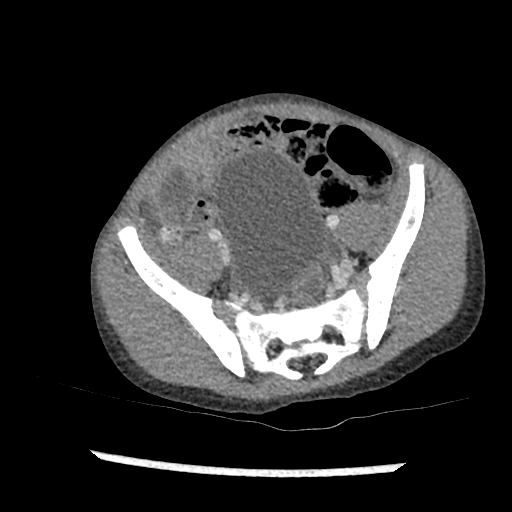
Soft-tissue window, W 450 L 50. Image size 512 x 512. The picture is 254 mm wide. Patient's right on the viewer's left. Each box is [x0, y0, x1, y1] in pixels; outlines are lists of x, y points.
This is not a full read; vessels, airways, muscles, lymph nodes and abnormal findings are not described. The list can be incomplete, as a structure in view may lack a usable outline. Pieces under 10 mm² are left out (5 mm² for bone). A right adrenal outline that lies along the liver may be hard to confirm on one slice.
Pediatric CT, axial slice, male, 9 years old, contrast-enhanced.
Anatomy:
Small intestine at outline 256,112 334,122 323,144 333,164 325,166 310,184 301,170 279,151 257,148 238,153 222,162 213,175 212,198 217,222 182,237 163,240 158,227 140,210 161,165 180,149 244,115. Urinary bladder at outline 255,150 281,154 302,174 323,220 328,240 326,254 288,291 269,296 248,291 238,278 214,194 218,169 231,158. Large intestine at outline 317,265 320,265 324,273 324,287 322,291 316,297 306,302 300,302 293,299 291,296 292,290; outline 341,123 360,127 386,150 393,161 394,178 387,192 366,196 345,211 328,214 320,209 313,186 321,171 334,165 325,150 325,141 333,127. Bones at outline 126,226 135,229 144,251 172,279 209,298 213,314 234,334 238,332 236,316 241,311 257,316 314,308 354,289 365,308 357,350 319,374 315,371 328,358 325,353 315,351 292,356 286,360 286,366 301,376 290,379 273,371 255,369 237,335 244,371 242,376 237,375 221,362 181,312 140,277 118,235 with a hole 326,323 342,332 346,342 344,346 313,341 with a hole 274,337 288,344 304,338 311,342 303,344 299,351 286,349 269,362 264,348; [226, 302, 241, 309]; outline 414,163 423,165 422,220 401,265 386,328 378,343 371,349 365,330 368,318 366,286 371,278 369,266 383,252 399,223 409,193 409,167. The skin surface is at outline 270,93 297,94 328,103 419,144 452,170 467,192 481,236 485,291 479,320 472,333 458,346 389,385 358,395 301,402 255,415 203,409 157,397 136,386 118,369 100,336 91,297 91,266 96,242 139,171 176,131 216,106.